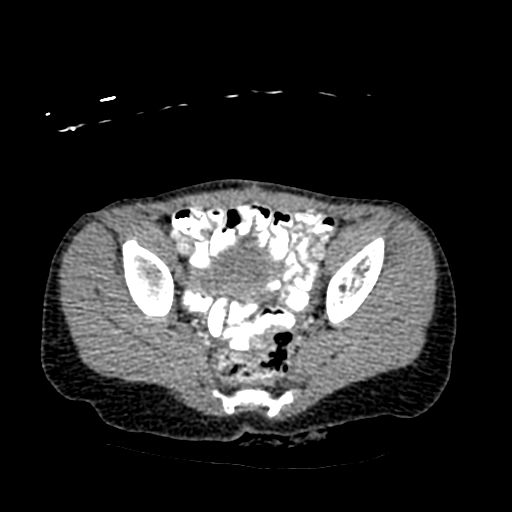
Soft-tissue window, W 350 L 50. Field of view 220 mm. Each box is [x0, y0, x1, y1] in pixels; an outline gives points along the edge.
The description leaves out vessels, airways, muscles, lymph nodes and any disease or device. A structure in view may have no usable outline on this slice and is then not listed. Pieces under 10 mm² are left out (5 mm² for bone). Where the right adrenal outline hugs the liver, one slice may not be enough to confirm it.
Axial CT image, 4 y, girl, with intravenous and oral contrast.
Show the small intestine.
Outline 249,200 294,212 324,212 337,218 338,222 332,238 321,234 309,246 309,253 320,262 320,268 298,326 295,329 270,326 256,347 240,349 213,341 183,307 188,262 194,247 191,240 170,223 170,214 183,206 214,208; 31.4 cm².
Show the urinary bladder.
Outline 233,243 255,246 265,251 271,259 271,271 265,289 254,300 210,293 204,287 202,275 205,269 223,248; 5.7 cm².
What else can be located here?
- Rectum: outline 277,327 290,328 297,332 291,369 282,381 276,384 260,384 233,389 216,379 210,369 209,360 218,349 226,348 238,353 254,351 262,345 266,334; 6.5 cm²
- Bones: outline 128,240 135,240 139,246 160,259 169,270 173,283 173,295 170,308 163,316 149,316 146,314 134,301 130,293 125,278 123,261 123,245; outline 250,389 263,391 272,400 278,400 287,392 291,392 292,400 288,403 283,404 278,411 272,416 268,415 268,411 270,409 268,405 262,403 256,404 253,402 240,402 235,405 233,407 233,411 229,413 224,408 222,398 214,395 213,393 215,390 222,396 232,398 238,392; outline 378,238 383,240 383,259 375,283 354,312 337,323 332,322 328,317 326,308 331,279 345,263
- Skin surface: outline 220,179 257,180 338,196 388,200 405,207 429,227 447,260 456,301 451,368 441,394 432,405 412,416 376,417 351,422 303,445 265,446 185,441 125,431 112,426 92,409 63,395 52,385 44,372 40,353 43,297 52,258 70,227 84,215 119,200